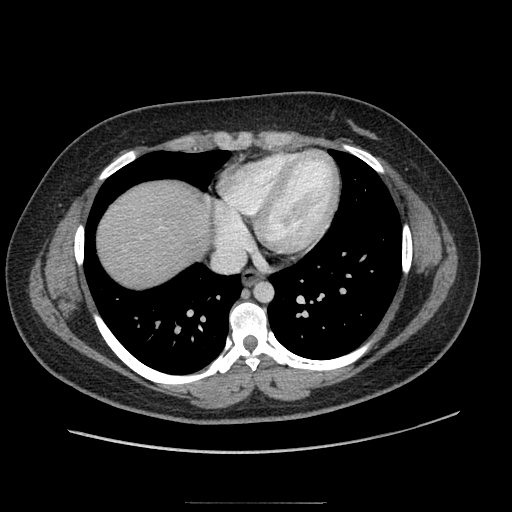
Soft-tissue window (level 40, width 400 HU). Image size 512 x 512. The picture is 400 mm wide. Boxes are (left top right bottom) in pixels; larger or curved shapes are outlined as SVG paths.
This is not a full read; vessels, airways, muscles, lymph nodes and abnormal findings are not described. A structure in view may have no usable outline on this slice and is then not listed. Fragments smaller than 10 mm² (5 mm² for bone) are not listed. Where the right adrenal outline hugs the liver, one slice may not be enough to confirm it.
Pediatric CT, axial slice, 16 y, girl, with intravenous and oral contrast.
Anatomy:
| Label | Position |
|---|---|
| Right breast | outline M162 104L172 106L176 114L175 121L164 130L118 149L79 169L69 172H63L60 169L59 162L65 150L90 128L124 112Z; about 22.3 cm² on this slice |
| Right lung | outline M213 150H226L229 156L213 173L206 189L177 177L140 181L107 205L93 234L94 253L99 265L111 280L126 290H151L195 264H201L220 276L239 277L241 290L227 313V333L221 350L195 371L168 373L147 365L131 353L98 310L84 271L86 224L102 185L131 162L151 152L199 154Z with a hole M190 307L194 314L188 318L185 311Z with a hole M202 314L206 317L203 323L199 321Z with a hole M176 318L182 327L177 335L173 332Z with a hole M156 319H160L162 323L160 328L154 331L153 322Z with a hole M198 323L204 328L203 334L197 328Z; about 89.5 cm² on this slice |
| Liver | outline M158 180L181 182L199 195L209 218L210 245L201 257L166 281L147 289H132L116 281L102 266L96 246L97 229L108 207L121 194L133 186Z; about 58.9 cm² on this slice |
| Heart | outline M302 148L327 152L335 162L340 179L335 212L319 240L293 261L270 269L252 267L223 252L216 244L214 227V188L221 170L249 154Z; about 76.1 cm² on this slice |
| Esophagus | outline M247 269L256 270L262 276V278L257 283L250 287L244 285L242 282V273L244 270Z; about 1.8 cm² on this slice |
| Spinal canal | outline M247 336H253L257 340V344L253 349L248 350L244 346L243 341Z |
| Left lung | outline M332 150L350 154L364 162L387 189L401 224V272L395 292L379 322L355 348L336 357L313 359L291 351L276 338L268 318V307L276 294L270 277L297 264L324 240L330 229L342 194V174L330 154Z with a hole M364 253L368 255L359 264L357 261Z with a hole M339 287L348 291L341 296L337 291Z with a hole M321 291L326 296L317 302L315 298Z with a hole M300 293L306 298L305 304L295 302Z with a hole M302 309L308 311V318L295 316Z; about 98.4 cm² on this slice |
| Left breast | outline M318 93L352 98L391 115L412 132L414 144L411 151L404 157H392L357 139L306 124L298 115V106L305 97Z; about 26.0 cm² on this slice |
| Skeleton | outline M79 227L83 229V258L79 263L76 260L74 254V239Z; outline M247 302L263 310L267 332H271L282 346L297 356L309 360H332L362 348L364 350L352 362L337 368L328 370L295 368L278 362L264 352L254 355L258 340L254 335L248 334L242 343L249 354L239 355L224 372L218 369L191 382L165 384L144 377L126 364L104 339L96 321L98 317L118 342L145 366L170 376L190 377L206 372L220 356L223 358L234 346L231 314L237 306Z; outline M129 152H132L134 155V157L130 161H128L109 175L103 178L100 177L107 167Z; (226 339 231 348); (245 357 259 370); outline M344 146H348L366 152L378 162L382 170L380 171L375 169Z; outline M405 226L409 230L412 248L411 261L409 268L407 270L403 267L402 264V242Z |
| Outer skin contour | outline M277 92H327L372 104L394 116L418 136L454 177L473 216L479 240L480 265L473 304L450 347L414 379L361 403L300 419L239 425H194L132 413L95 399L51 374L31 353L16 328L8 303L4 266L16 224L59 154L96 124L136 108Z |